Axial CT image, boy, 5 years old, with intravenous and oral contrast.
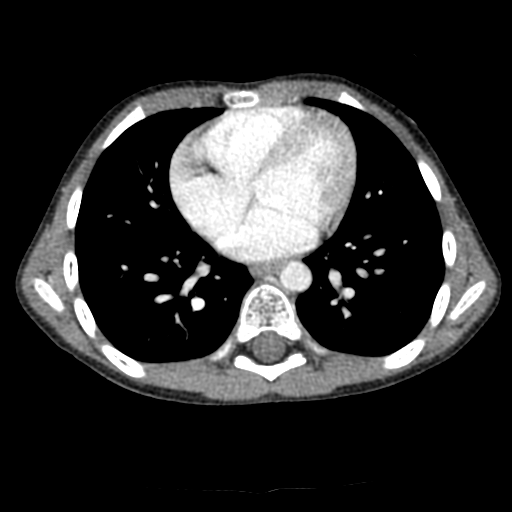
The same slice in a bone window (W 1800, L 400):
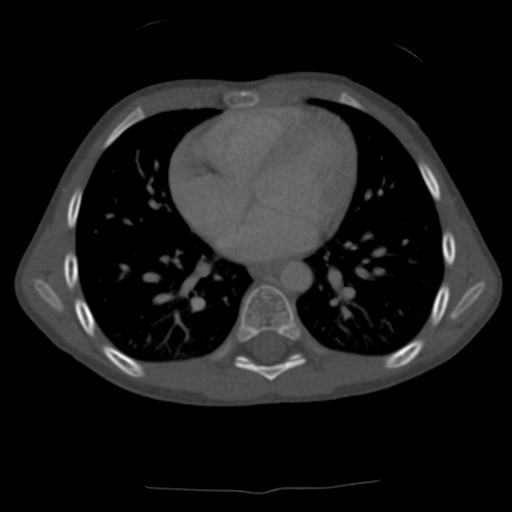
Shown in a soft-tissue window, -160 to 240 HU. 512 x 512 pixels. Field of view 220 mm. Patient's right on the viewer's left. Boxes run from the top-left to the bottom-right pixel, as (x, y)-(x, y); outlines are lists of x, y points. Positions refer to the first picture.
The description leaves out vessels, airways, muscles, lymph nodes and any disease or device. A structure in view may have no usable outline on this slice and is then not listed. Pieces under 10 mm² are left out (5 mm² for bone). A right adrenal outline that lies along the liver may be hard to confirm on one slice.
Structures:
[{"structure": "right lung", "location": ["outline (202, 108) (211, 109) (214, 113) (188, 130) (177, 143) (169, 159) (167, 183) (175, 208) (189, 229) (210, 248) (212, 258) (203, 255) (176, 289) (157, 294) (153, 302) (182, 303) (192, 312) (202, 310) (206, 301) (195, 287) (212, 273) (214, 262) (218, 260) (242, 266) (250, 282) (241, 297) (235, 321) (214, 349) (179, 359) (139, 359) (121, 350) (108, 338) (84, 295) (76, 252) (76, 228) (82, 197) (102, 154) (130, 127) (161, 112) with a hole (146, 272) (157, 273) (160, 279) (145, 282) (142, 275)"]},
{"structure": "heart", "location": ["outline (284, 105) (329, 112) (346, 128) (355, 158) (347, 204) (327, 236) (304, 253) (251, 262) (228, 257) (216, 251) (192, 227) (176, 204) (170, 182) (172, 157) (191, 131) (214, 118) (244, 109)"]},
{"structure": "spinal canal", "location": ["(252, 336)-(285, 363)"]},
{"structure": "esophagus", "location": ["(264, 265)-(280, 273)"]},
{"structure": "left lung", "location": ["outline (320, 102) (349, 106) (384, 126) (415, 163) (439, 221) (443, 272) (429, 313) (407, 342) (387, 353) (364, 354) (329, 347) (309, 331) (298, 314) (297, 301) (315, 279) (309, 260) (339, 229) (358, 176) (358, 151) (350, 127) with a hole (364, 259) (368, 260) (365, 265) (368, 268) (381, 267) (384, 273) (370, 280) (360, 278) (354, 268) with a hole (329, 265) (335, 266) (356, 290) (349, 307) (352, 315) (345, 320) (328, 302) (332, 294) (326, 278)"]},
{"structure": "bones", "location": ["(35, 279)-(63, 310)", "(63, 252)-(77, 289)", "(66, 189)-(81, 227)", "(74, 298)-(95, 336)", "outline (105, 345) (112, 347) (138, 363) (142, 367) (144, 374) (142, 376) (135, 377) (122, 371) (103, 352) (102, 347)", "outline (137, 107) (141, 108) (144, 116) (125, 128) (109, 144) (104, 147) (104, 143) (111, 132)", "(218, 344)-(229, 356)", "(223, 91)-(256, 106)", "outline (294, 354) (300, 354) (305, 359) (305, 361) (298, 366) (282, 372) (272, 380) (269, 380) (258, 373) (239, 368) (234, 363) (238, 356) (243, 356) (256, 365) (273, 366) (276, 364) (283, 363)", "(237, 284)-(300, 341)", "(339, 92)-(361, 107)", "outline (415, 340) (422, 340) (423, 345) (412, 360) (405, 365) (396, 368) (387, 368) (385, 366) (385, 359) (387, 357)", "(419, 162)-(440, 200)", "(431, 284)-(449, 325)", "(442, 232)-(456, 265)", "outline (482, 281) (484, 283) (484, 286) (479, 295) (454, 319) (451, 318) (450, 314) (463, 295) (472, 286)"]},
{"structure": "skin surface", "location": ["outline (289, 73) (320, 73) (349, 80) (398, 108) (427, 139) (474, 221) (499, 275) (497, 303) (474, 336) (434, 367) (381, 389) (331, 399) (245, 405) (191, 404) (142, 395) (106, 379) (53, 342) (22, 306) (16, 288) (17, 273) (66, 169) (97, 123) (128, 96) (158, 84) (186, 80) (249, 81)"]}]